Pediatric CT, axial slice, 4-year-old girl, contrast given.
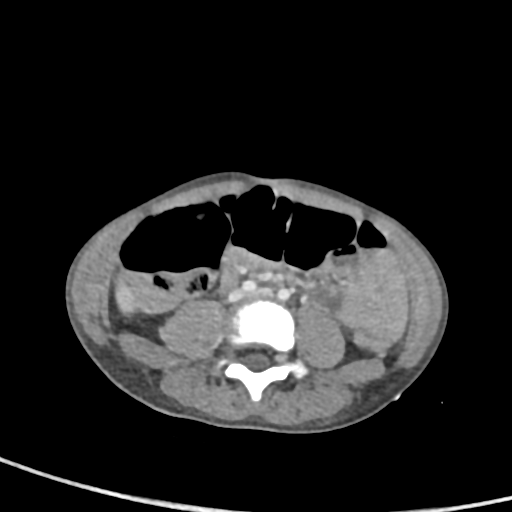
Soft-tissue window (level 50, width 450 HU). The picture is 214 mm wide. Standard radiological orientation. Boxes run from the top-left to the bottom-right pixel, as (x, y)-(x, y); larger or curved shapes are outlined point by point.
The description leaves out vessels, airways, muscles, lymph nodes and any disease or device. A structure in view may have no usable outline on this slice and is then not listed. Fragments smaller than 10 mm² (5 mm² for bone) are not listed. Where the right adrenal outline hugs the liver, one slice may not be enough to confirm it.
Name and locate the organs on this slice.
Liver: (114, 276)-(135, 318); 1.0 cm²
Large intestine: outline (257, 183) (267, 183) (285, 196) (368, 218) (381, 229) (390, 245) (355, 263) (316, 273) (299, 272) (231, 247) (223, 258) (217, 283) (208, 292) (163, 313) (140, 313) (116, 266) (118, 246) (129, 229) (146, 214); (350, 330)-(392, 355); 35.1 cm²
Small intestine: outline (392, 248) (403, 270) (409, 295) (407, 323) (398, 341) (365, 329) (347, 327) (311, 295) (310, 289) (317, 285) (320, 275) (358, 264); 10.4 cm²
Bones: (218, 360)-(225, 367); outline (232, 363) (239, 363) (245, 366) (250, 371) (256, 373) (262, 372) (271, 367) (299, 363) (305, 369) (305, 372) (301, 376) (298, 376) (294, 371) (291, 370) (283, 379) (271, 381) (261, 391) (260, 398) (255, 401) (252, 399) (248, 389) (240, 379) (229, 377) (225, 374) (226, 369); (232, 302)-(294, 351)
Skin surface: outline (219, 172) (238, 172) (267, 180) (303, 180) (337, 191) (401, 224) (433, 257) (447, 291) (448, 311) (443, 335) (422, 372) (385, 407) (351, 425) (320, 433) (285, 434) (218, 427) (170, 416) (141, 403) (114, 384) (88, 355) (72, 327) (65, 296) (71, 264) (82, 246) (118, 216) (184, 182)